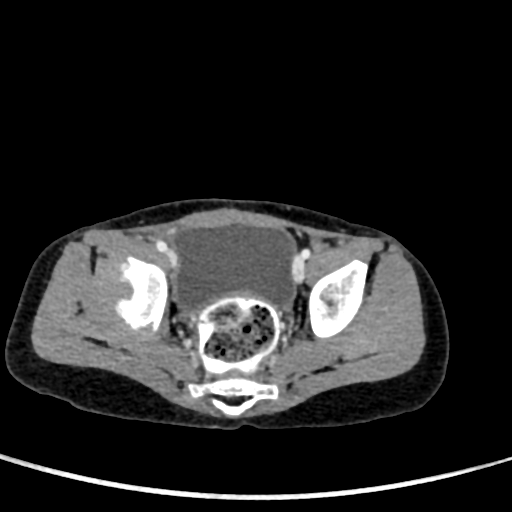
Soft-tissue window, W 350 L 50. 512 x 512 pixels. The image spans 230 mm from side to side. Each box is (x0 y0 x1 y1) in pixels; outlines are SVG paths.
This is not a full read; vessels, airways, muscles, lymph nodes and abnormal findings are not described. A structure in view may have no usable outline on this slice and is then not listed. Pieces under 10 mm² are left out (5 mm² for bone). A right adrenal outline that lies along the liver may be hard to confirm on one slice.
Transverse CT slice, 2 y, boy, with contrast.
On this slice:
[{"structure": "large intestine", "location": ["(198 295 246 331)"]},
{"structure": "urinary bladder", "location": ["outline M231 221L278 227L295 240L297 248L291 266L295 296L286 308L281 309L248 294L219 297L196 313H188L178 304L173 287L178 256L170 243V233L177 228Z"]},
{"structure": "rectum", "location": ["outline M250 297L269 303L279 316L280 332L274 350L260 361L253 375L247 376L235 369L223 375L210 373L200 358V336L208 330L232 326L239 322Z"]},
{"structure": "skeleton", "location": ["(118 258 166 327)", "outline M231 379L247 380L257 384L273 386L276 388L277 394L272 398L266 397L257 399L241 412L237 414H231L219 408L215 403L220 402L227 406L238 407L248 401L251 396L237 393H215L207 387L197 396H195L191 391L192 386L204 387L215 382Z", "outline M355 260L362 262L366 267L359 306L344 327L332 335L321 337L314 332L310 320V295L312 290L325 276Z"]},
{"structure": "outer skin contour", "location": ["outline M196 198L266 200L302 206L377 229L405 246L433 280L447 321V366L431 398L407 413L356 425L287 430L198 429L91 413L37 393L11 374L1 356L2 344L28 273L49 244L71 231L102 220L165 202Z"]}]